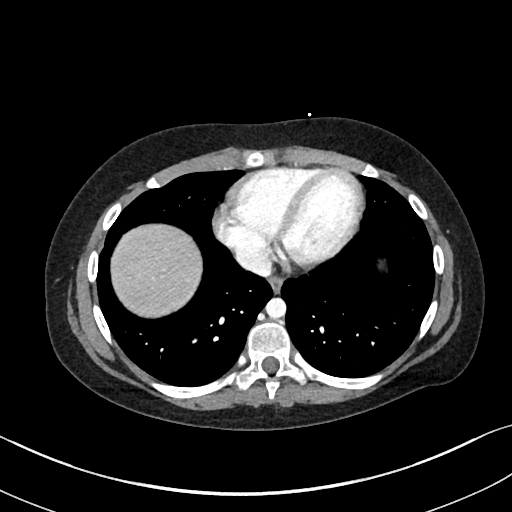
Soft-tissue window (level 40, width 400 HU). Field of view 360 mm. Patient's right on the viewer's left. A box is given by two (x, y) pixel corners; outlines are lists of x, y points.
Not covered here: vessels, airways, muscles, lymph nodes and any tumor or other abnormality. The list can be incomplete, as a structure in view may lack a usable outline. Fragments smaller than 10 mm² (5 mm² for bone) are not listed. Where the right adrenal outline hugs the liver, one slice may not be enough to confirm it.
CT, axial slice, 13 y, boy, with contrast.
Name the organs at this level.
Vertebral canal, right lung, left lung, heart, esophagus and liver.
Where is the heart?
Outline (269, 167) (339, 168) (355, 177) (361, 186) (364, 206) (353, 235) (338, 251) (314, 267) (263, 276) (241, 266) (232, 251) (214, 234) (216, 208) (230, 188) (244, 175).
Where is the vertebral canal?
Outline (268, 356) (272, 356) (278, 360) (278, 367) (274, 372) (267, 372) (262, 367) (262, 362).
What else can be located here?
- Right lung: outline (229, 169) (239, 169) (243, 174) (229, 188) (215, 211) (213, 232) (244, 269) (269, 283) (273, 295) (258, 314) (242, 352) (226, 373) (203, 385) (167, 384) (135, 365) (113, 338) (98, 303) (98, 257) (108, 230) (125, 206) (139, 194) (158, 188) (182, 174) with a hole (152, 223) (171, 225) (185, 232) (196, 244) (202, 259) (200, 281) (191, 298) (174, 312) (155, 318) (130, 311) (116, 295) (110, 275) (111, 256) (121, 237) (135, 227)
- Left lung: outline (362, 177) (374, 178) (392, 188) (423, 223) (431, 243) (433, 290) (411, 342) (399, 355) (368, 375) (340, 377) (325, 373) (309, 363) (294, 344) (286, 326) (288, 306) (282, 296) (282, 287) (287, 280) (308, 276) (335, 261) (361, 231) (368, 203) (368, 190) with a hole (379, 252) (388, 253) (394, 262) (387, 280) (381, 279) (372, 269) (374, 256)
- Esophagus: (271, 278)-(281, 289)
- Liver: outline (147, 224) (171, 225) (188, 234) (199, 250) (202, 264) (199, 282) (190, 299) (174, 311) (157, 317) (145, 317) (129, 310) (118, 298) (111, 278) (111, 259) (117, 243) (130, 230)
- Bone: outline (92, 252) (95, 252) (97, 255) (97, 272) (95, 278) (91, 281) (88, 277) (87, 266) (89, 257); outline (94, 306) (99, 308) (105, 320) (109, 330) (109, 341) (104, 337) (96, 323) (93, 314); outline (116, 204) (119, 204) (120, 206) (119, 213) (110, 226) (104, 229) (104, 217) (110, 208); (147, 178)-(159, 187); outline (265, 323) (277, 324) (285, 331) (289, 341) (288, 361) (303, 374) (302, 380) (290, 375) (278, 376) (276, 373) (280, 368) (279, 360) (273, 355) (267, 355) (261, 361) (261, 368) (267, 376) (257, 378) (246, 389) (241, 389) (234, 378) (230, 383) (226, 383) (209, 393) (178, 398) (163, 393) (153, 385) (193, 388) (213, 382) (221, 383) (234, 373) (238, 375) (248, 368) (252, 362) (248, 353) (248, 341) (251, 331); (240, 359)-(244, 363); (248, 153)-(263, 165); (266, 382)-(278, 398); outline (296, 354) (299, 354) (302, 359) (315, 370) (329, 376) (337, 378) (369, 378) (373, 376) (380, 377) (373, 384) (360, 389) (336, 387) (320, 381) (316, 378) (317, 376) (315, 374) (309, 376) (304, 369) (296, 362); (362, 165)-(377, 176); outline (411, 195) (415, 196) (421, 202) (426, 211) (426, 217) (421, 217) (414, 210) (409, 200) (409, 197); outline (433, 302) (435, 302) (437, 305) (435, 315) (429, 327) (421, 336) (420, 332) (422, 322); outline (436, 246) (438, 246) (441, 249) (443, 254) (443, 269) (440, 273) (436, 270) (434, 266) (434, 248)
- Body surface (skin): outline (310, 117) (348, 118) (387, 130) (418, 150) (449, 186) (471, 229) (483, 271) (483, 318) (477, 345) (466, 367) (448, 382) (424, 387) (356, 415) (316, 425) (268, 431) (214, 429) (157, 419) (117, 405) (81, 383) (62, 364) (52, 346) (46, 321) (44, 274) (56, 228) (85, 182) (120, 149) (160, 130) (192, 124) (265, 124)